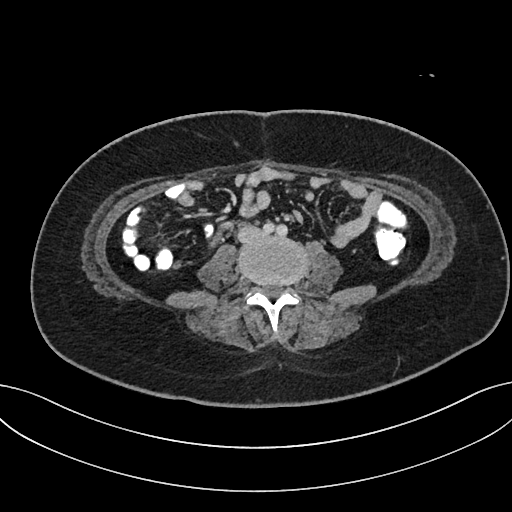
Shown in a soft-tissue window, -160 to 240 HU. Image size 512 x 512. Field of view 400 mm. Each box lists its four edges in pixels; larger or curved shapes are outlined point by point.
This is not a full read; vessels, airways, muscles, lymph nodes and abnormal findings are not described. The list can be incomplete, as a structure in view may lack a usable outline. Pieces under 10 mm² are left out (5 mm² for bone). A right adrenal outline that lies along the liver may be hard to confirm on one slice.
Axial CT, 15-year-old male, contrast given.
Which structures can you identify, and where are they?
| Structure | Location |
|---|---|
| Small bowel | outline (140, 204) (146, 207) (147, 212) (136, 225) (138, 236) (134, 245) (138, 253) (140, 255) (147, 256) (149, 260) (149, 266) (146, 270) (139, 269) (134, 264) (132, 258) (127, 255) (122, 248) (122, 233) (126, 220) (130, 212); outline (161, 248) (167, 248) (172, 254) (171, 265) (164, 270) (158, 269) (155, 263) (156, 254); outline (188, 180) (200, 181) (203, 183) (203, 188) (201, 190) (197, 191) (191, 189) (188, 191) (194, 198) (194, 203) (192, 205) (184, 206) (180, 203) (177, 198) (168, 197) (165, 194) (166, 190); outline (226, 221) (231, 222) (230, 226) (223, 232) (217, 245) (213, 248) (210, 247) (205, 237) (203, 228) (204, 226) (208, 223) (212, 224) (214, 234) (217, 230) (218, 225); outline (263, 167) (290, 172) (295, 177) (294, 179) (273, 178) (270, 180) (260, 181) (253, 188) (253, 191) (256, 193) (260, 190) (265, 190) (269, 194) (270, 203) (265, 209) (259, 210) (254, 215) (244, 217) (239, 213) (242, 203) (242, 192) (244, 184) (242, 183) (237, 186) (234, 182) (235, 176) (237, 174) (256, 172); left=292, top=210, right=302, bottom=223; left=304, top=190, right=313, bottom=201; outline (313, 176) (320, 178) (328, 178) (330, 181) (323, 183) (319, 187) (314, 189) (311, 187) (309, 183) (310, 178); outline (343, 179) (364, 186) (369, 193) (373, 190) (381, 192) (383, 202) (390, 202) (406, 216) (406, 224) (399, 228) (379, 221) (375, 216) (372, 216) (368, 226) (361, 233) (343, 247) (337, 248) (330, 241) (330, 235) (334, 232) (337, 225) (345, 224) (359, 217) (366, 199) (365, 197) (352, 197) (341, 185) (340, 183) |
| Large bowel | left=186, top=261, right=192, bottom=264; outline (379, 223) (385, 224) (399, 230) (405, 238) (405, 245) (399, 251) (399, 262) (395, 265) (390, 265) (379, 254) (373, 234) (374, 226) |
| Bone | outline (256, 293) (260, 293) (265, 296) (271, 304) (274, 304) (282, 295) (286, 293) (288, 293) (298, 301) (294, 304) (284, 304) (280, 308) (278, 313) (277, 327) (274, 330) (266, 310) (259, 304) (249, 304) (247, 302) (248, 298) |
| Body surface (skin) | outline (222, 110) (328, 110) (357, 114) (410, 130) (456, 157) (475, 177) (489, 199) (510, 253) (510, 295) (492, 332) (472, 349) (418, 377) (361, 397) (306, 407) (234, 409) (164, 399) (115, 385) (60, 358) (38, 328) (30, 294) (34, 250) (44, 219) (58, 192) (86, 159) (115, 139) (170, 118) |